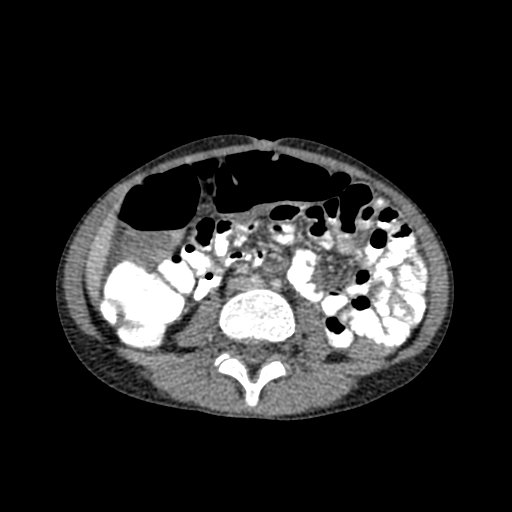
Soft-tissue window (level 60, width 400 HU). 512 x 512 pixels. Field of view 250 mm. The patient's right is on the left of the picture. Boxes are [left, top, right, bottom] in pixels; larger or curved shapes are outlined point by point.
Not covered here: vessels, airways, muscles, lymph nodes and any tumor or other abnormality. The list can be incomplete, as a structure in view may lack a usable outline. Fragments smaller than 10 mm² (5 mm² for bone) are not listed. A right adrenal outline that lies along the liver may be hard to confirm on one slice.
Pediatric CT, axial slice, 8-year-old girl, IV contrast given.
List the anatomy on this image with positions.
[{"structure": "liver", "location": ["outline 113,209 115,209 116,211 101,268 97,298 96,300 94,300 90,294 86,278 86,259 96,234"]},
{"structure": "large intestine", "location": ["outline 251,148 290,152 332,171 347,170 353,179 337,196 316,203 282,202 262,215 246,219 210,213 199,215 179,249 179,255 191,268 196,280 185,300 182,315 166,330 157,348 143,350 125,344 99,308 105,265 124,193 139,178 154,170", "[348, 337, 396, 360]"]},
{"structure": "small intestine", "location": ["outline 357,180 370,184 403,214 417,236 416,248 429,273 425,312 401,345 388,345 356,334 346,347 332,347 326,339 322,310 317,304 304,299 276,275 262,272 244,261 229,266 219,285 206,297 194,299 198,274 181,250 200,217 249,222 281,205 312,206 334,200"]},
{"structure": "skeleton", "location": ["outline 222,354 227,354 230,358 236,359 244,367 248,381 253,384 257,382 262,368 273,361 278,361 284,367 285,372 266,382 259,391 256,403 254,405 250,405 246,401 246,390 242,384 232,375 220,371 220,365 215,364 216,359", "outline 251,289 269,290 284,299 293,318 294,331 290,335 282,340 271,341 252,335 240,338 230,337 223,331 219,324 223,307 232,298"]},
{"structure": "outer skin contour", "location": ["outline 218,135 239,135 267,142 304,139 324,144 389,180 428,218 449,257 454,285 453,305 439,347 413,379 379,399 340,413 301,420 263,420 222,417 143,401 105,384 80,361 66,338 56,303 58,265 76,224 88,208 115,184 180,146"]}]